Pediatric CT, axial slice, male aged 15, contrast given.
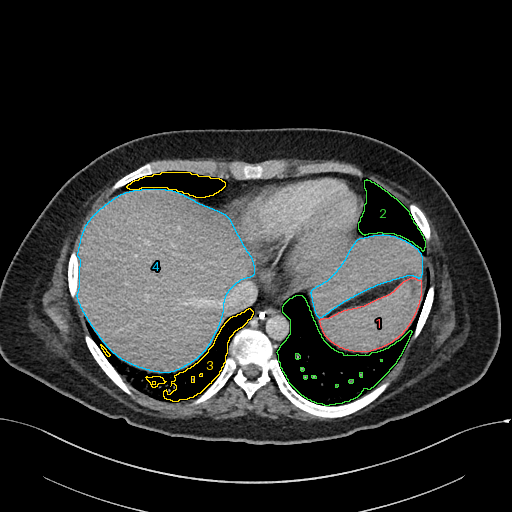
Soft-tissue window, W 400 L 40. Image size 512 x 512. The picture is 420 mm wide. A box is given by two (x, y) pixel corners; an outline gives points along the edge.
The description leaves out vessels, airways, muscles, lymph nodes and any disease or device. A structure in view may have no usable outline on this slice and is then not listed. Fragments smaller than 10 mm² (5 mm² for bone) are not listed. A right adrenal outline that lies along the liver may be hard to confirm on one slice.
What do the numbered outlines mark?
1: spleen
2: left lung
3: right lung
4: liver
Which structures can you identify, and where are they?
Liver: outline (141, 189) (172, 190) (225, 214) (254, 265) (254, 274) (241, 279) (226, 294) (219, 325) (206, 349) (190, 363) (170, 372) (138, 367) (113, 353) (88, 321) (76, 296) (80, 265) (77, 252) (85, 225) (118, 195); outline (382, 234) (405, 240) (418, 249) (422, 256) (421, 277) (407, 275) (378, 284) (344, 301) (319, 318) (314, 310) (311, 290) (337, 270) (357, 239)
Right lung: (100, 344)-(110, 356); (126, 172)-(225, 197); outline (146, 376) (160, 376) (166, 381) (164, 383) (159, 383) (155, 387) (152, 387) (146, 379); outline (248, 308) (253, 311) (253, 314) (229, 338) (225, 362) (219, 374) (211, 383) (200, 393) (187, 399) (172, 401) (164, 398) (164, 390) (166, 389) (169, 394) (176, 388) (173, 383) (170, 386) (171, 381) (175, 379) (174, 375) (196, 363) (213, 344) (224, 323) (230, 317)
Heart: outline (320, 177) (344, 180) (359, 193) (362, 202) (355, 237) (339, 264) (324, 280) (303, 288) (254, 258) (236, 229) (228, 206) (258, 186)
Vertebral canal: (244, 363)-(259, 377)
Esophagus: (256, 308)-(276, 323)
Left lung: outline (295, 295) (305, 298) (323, 339) (344, 355) (368, 355) (387, 348) (409, 330) (412, 332) (396, 363) (373, 387) (364, 388) (357, 397) (342, 403) (316, 403) (301, 395) (288, 382) (276, 352) (290, 333) (290, 320) (282, 312) (282, 306); outline (366, 179) (387, 191) (409, 211) (425, 240) (423, 251) (411, 241) (393, 233) (378, 232) (364, 235) (359, 231) (358, 222) (366, 202) (366, 191) (364, 188) (364, 180)
Spleen: outline (412, 277) (421, 280) (419, 304) (407, 328) (392, 342) (370, 351) (353, 351) (339, 347) (324, 335) (319, 322) (321, 318) (363, 306) (389, 294) (403, 281)
Bone: (68, 254)-(78, 294); outline (87, 337) (97, 346) (114, 369) (127, 388) (129, 392) (128, 393) (123, 390) (102, 369) (88, 347) (86, 341); outline (148, 165) (151, 172) (148, 172) (122, 185) (115, 187) (115, 185) (127, 175); outline (229, 359) (234, 362) (235, 367) (225, 383) (207, 399) (197, 402) (220, 376) (226, 365) (227, 360); outline (243, 330) (255, 330) (267, 338) (271, 346) (271, 354) (267, 361) (275, 360) (289, 386) (309, 402) (327, 407) (343, 406) (365, 397) (383, 385) (385, 387) (374, 399) (351, 413) (338, 417) (324, 417) (311, 414) (295, 405) (281, 391) (272, 369) (269, 368) (267, 370) (269, 380) (249, 398) (246, 391) (234, 378) (238, 371) (241, 370) (245, 383) (258, 383) (258, 378) (262, 375) (262, 367) (254, 362) (240, 363) (237, 357) (244, 356) (242, 348) (246, 346) (245, 342) (241, 338) (235, 344) (234, 339); (244, 166)-(261, 177); outline (411, 206) (415, 206) (426, 219) (429, 227) (428, 237) (424, 234) (414, 219) (410, 207); outline (431, 288) (433, 291) (431, 307) (421, 329) (416, 335) (416, 329) (422, 312) (422, 308) (424, 306) (424, 302) (426, 300) (428, 292)
Body surface (skin): outline (225, 128) (342, 130) (388, 144) (420, 164) (455, 205) (479, 249) (495, 289) (501, 332) (497, 350) (482, 376) (472, 385) (422, 411) (378, 427) (325, 441) (259, 445) (170, 437) (135, 427) (89, 409) (2, 359) (1, 279) (32, 225) (54, 195) (93, 160) (131, 140) (175, 130)